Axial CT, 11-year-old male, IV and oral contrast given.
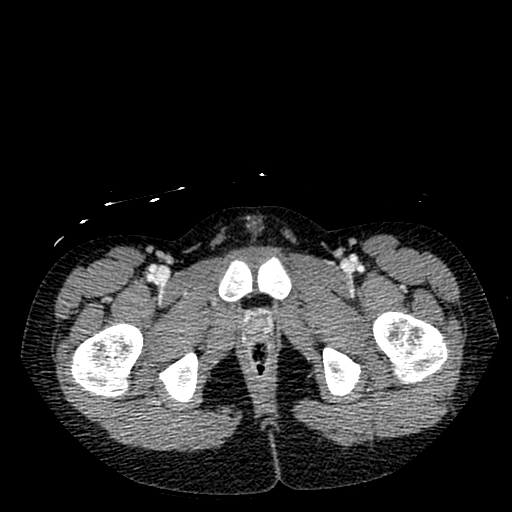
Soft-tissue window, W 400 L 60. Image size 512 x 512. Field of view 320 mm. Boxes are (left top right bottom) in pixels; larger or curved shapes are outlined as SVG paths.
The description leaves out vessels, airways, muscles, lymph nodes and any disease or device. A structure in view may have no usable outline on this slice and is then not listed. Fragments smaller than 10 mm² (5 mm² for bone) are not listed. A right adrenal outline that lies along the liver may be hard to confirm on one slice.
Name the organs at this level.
Rectum, prostate, right proximal femur and left proximal femur.
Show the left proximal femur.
Outline M388 311L403 312L418 318L434 327L443 336L447 359L437 371L418 383H403L395 377L391 361L374 338L372 328L375 319L381 313Z.
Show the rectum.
Outline M255 335L266 336L269 340L271 347L269 369L267 373L261 378L254 376L250 372L246 361V344L250 338Z.
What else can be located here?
Prostate: outline M254 309H266L270 311L273 323L270 332L257 334L247 333L246 317L248 312Z
Right proximal femur: outline M124 322L135 325L144 335L141 352L128 376L127 392L120 398H108L81 388L70 372L74 351L96 332Z
Other bones: outline M190 352L196 356L198 362L195 384L196 387L189 399L190 400L182 402L170 396L165 387V384L159 378V375L161 372Z; outline M236 260L243 262L250 271L252 278L251 291H249L234 301H228L220 296L218 290L220 283L231 263Z; outline M273 257L278 260L289 278L291 284L289 292L285 297L281 299L276 298L267 292L261 291L257 281L258 271L260 267Z; outline M327 347H330L344 354L354 363L359 365L360 372L358 380L350 391L343 395L333 394L326 383L323 364V351Z
Skin surface: outline M238 206L287 208L330 229L372 222L421 224L447 238L473 269L495 322L496 336L491 354L475 386L448 423L418 452L389 473L357 485L310 491L275 487L250 495L218 496L160 489L128 477L88 448L58 417L32 379L22 356L28 312L42 280L66 252L105 236L135 234L176 238L208 216Z